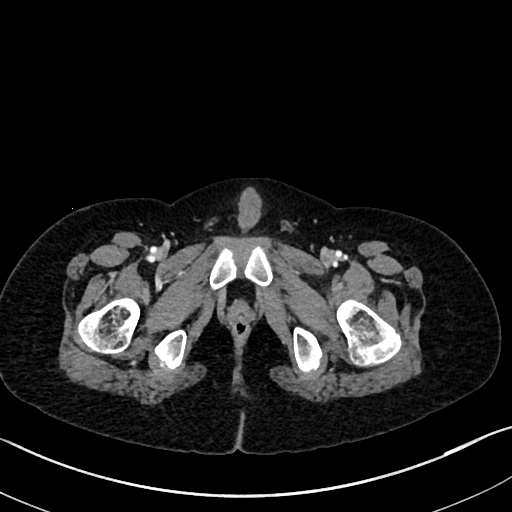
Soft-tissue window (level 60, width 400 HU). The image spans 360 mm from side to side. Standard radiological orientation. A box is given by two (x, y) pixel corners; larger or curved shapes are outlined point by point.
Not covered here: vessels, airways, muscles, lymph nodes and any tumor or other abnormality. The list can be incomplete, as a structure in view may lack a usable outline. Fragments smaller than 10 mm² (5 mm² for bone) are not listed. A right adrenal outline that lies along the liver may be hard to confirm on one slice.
Axial CT, 13-year-old male, contrast given.
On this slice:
[{"structure": "rectum", "location": ["(232, 320)-(249, 339)"]},
{"structure": "prostate", "location": ["(226, 298)-(254, 324)"]},
{"structure": "right proximal femur", "location": ["(78, 298)-(139, 353)"]},
{"structure": "left proximal femur", "location": ["outline (346, 301) (360, 303) (397, 332) (399, 346) (394, 354) (374, 365) (360, 365) (350, 358) (348, 340) (336, 315) (339, 307)"]},
{"structure": "other bones", "location": ["(155, 330)-(186, 369)", "(210, 249)-(235, 288)", "(245, 247)-(272, 285)", "(293, 327)-(321, 371)"]},
{"structure": "skin surface", "location": ["outline (255, 177) (278, 180) (335, 206) (365, 206) (405, 214) (431, 224) (451, 238) (481, 275) (497, 310) (501, 345) (489, 378) (475, 392) (454, 405) (380, 437) (307, 453) (262, 456) (236, 452) (214, 457) (138, 447) (76, 429) (25, 403) (1, 383) (1, 286) (28, 248) (50, 226) (68, 214) (98, 202) (120, 198) (169, 202) (214, 182)"]}]